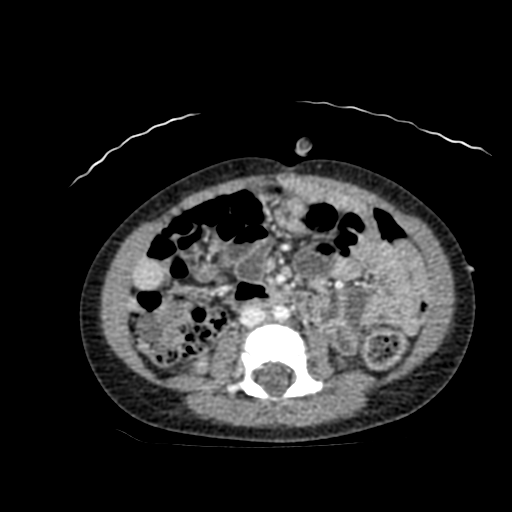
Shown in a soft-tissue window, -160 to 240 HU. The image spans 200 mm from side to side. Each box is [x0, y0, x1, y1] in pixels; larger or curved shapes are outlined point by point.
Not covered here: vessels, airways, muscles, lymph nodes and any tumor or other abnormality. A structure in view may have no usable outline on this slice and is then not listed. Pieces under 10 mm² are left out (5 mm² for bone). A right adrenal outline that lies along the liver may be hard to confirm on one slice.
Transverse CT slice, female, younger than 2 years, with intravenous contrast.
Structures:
[{"structure": "liver", "location": ["[133, 259, 163, 289]"], "area": "1.2 cm²"},
{"structure": "small intestine", "location": ["[192, 261, 226, 286]", "outline 305,185 326,187 357,198 368,206 373,234 383,245 392,247 408,241 418,250 425,265 428,285 426,292 414,300 419,321 416,334 411,336 379,319 362,331 357,351 344,355 331,345 323,329 301,316 294,303 242,309 232,307 235,282 223,257 225,248 245,229 266,226 274,237 269,254 283,264 290,263 294,251 308,244 312,238 278,226 270,216 277,205"], "area": "31.5 cm²"},
{"structure": "large intestine", "location": ["outline 264,183 280,183 286,192 265,204 263,224 247,225 220,247 209,242 206,228 201,239 185,253 189,274 183,282 203,290 210,296 210,302 226,308 228,324 201,353 170,367 153,364 136,346 136,314 132,299 136,292 165,288 169,278 162,262 145,254 146,246 168,221 188,207 238,188", "[362, 328, 407, 371]", "[371, 206, 409, 244]", "[417, 297, 429, 319]"], "area": "22.2 cm²"},
{"structure": "right kidney", "location": ["[194, 355, 208, 373]"]},
{"structure": "left kidney", "location": ["[337, 356, 346, 368]"]},
{"structure": "bones", "location": ["outline 267,326 287,328 298,336 304,347 307,373 315,381 321,382 320,389 300,396 285,397 284,394 296,380 295,371 285,363 271,360 263,362 250,373 251,379 261,387 267,397 260,398 250,395 239,385 246,375 241,359 241,355 245,351 246,339 256,330"]},
{"structure": "skin surface", "location": ["outline 242,156 268,157 287,164 305,158 336,159 357,164 409,190 431,208 454,234 473,273 476,297 473,331 452,378 417,411 397,421 357,433 310,445 278,447 152,427 128,415 104,392 86,359 78,319 82,285 94,256 113,230 153,194 205,166"]}]